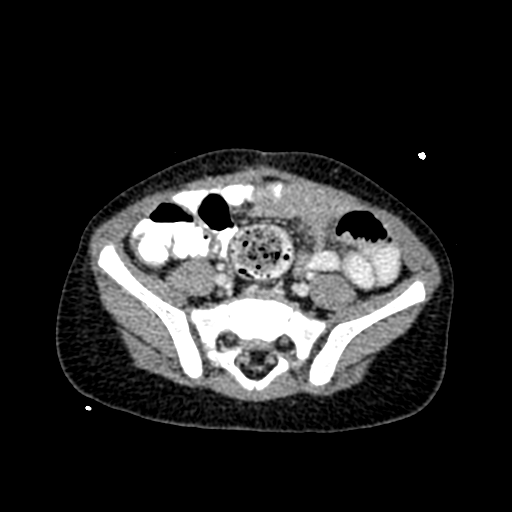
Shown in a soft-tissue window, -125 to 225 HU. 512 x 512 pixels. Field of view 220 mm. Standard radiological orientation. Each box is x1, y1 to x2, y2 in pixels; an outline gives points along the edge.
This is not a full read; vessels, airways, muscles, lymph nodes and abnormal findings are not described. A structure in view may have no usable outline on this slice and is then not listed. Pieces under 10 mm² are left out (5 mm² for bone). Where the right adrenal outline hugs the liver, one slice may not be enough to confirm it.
Axial CT image, 2-year-old male, with intravenous contrast.
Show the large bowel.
Outline [161, 199, 172, 200, 190, 211, 213, 236, 209, 255, 169, 261, 157, 269, 146, 267, 135, 258, 129, 247, 130, 233, 146, 210]; outline [260, 222, 280, 226, 288, 233, 294, 246, 294, 261, 284, 275, 275, 279, 245, 280, 240, 278, 232, 267, 229, 258, 230, 240, 242, 226].
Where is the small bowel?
Outline [269, 180, 305, 186, 358, 204, 376, 214, 397, 246, 401, 270, 396, 280, 385, 287, 362, 290, 339, 271, 309, 271, 294, 278, 292, 271, 297, 251, 300, 248, 312, 253, 313, 235, 305, 223, 281, 216, 249, 218, 236, 213, 234, 217, 238, 227, 227, 244, 229, 264, 226, 265, 214, 254, 214, 234, 187, 206, 172, 197, 179, 190].
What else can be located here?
Bone: outline [109, 245, 113, 246, 124, 266, 140, 284, 162, 301, 184, 313, 189, 334, 201, 362, 200, 375, 191, 377, 186, 373, 180, 362, 172, 336, 161, 318, 99, 265, 100, 253]; outline [245, 298, 274, 300, 310, 320, 324, 324, 303, 359, 298, 357, 296, 344, 286, 333, 269, 341, 260, 338, 243, 339, 230, 329, 221, 330, 216, 335, 212, 348, 221, 354, 238, 348, 233, 364, 249, 380, 263, 379, 281, 357, 287, 362, 287, 368, 261, 389, 244, 387, 232, 373, 208, 356, 211, 349, 202, 340, 191, 318, 194, 310, 209, 310]; outline [416, 281, 421, 282, 423, 285, 425, 294, 421, 301, 391, 313, 361, 330, 346, 344, 328, 381, 319, 385, 310, 381, 312, 364, 326, 344, 332, 330, 337, 325, 378, 310, 401, 295]
Body surface (skin): outline [226, 148, 304, 151, 343, 162, 395, 196, 435, 233, 451, 266, 453, 302, 444, 375, 436, 393, 423, 408, 390, 423, 339, 432, 268, 433, 205, 429, 152, 421, 108, 407, 88, 398, 69, 381, 56, 350, 56, 317, 68, 269, 90, 220, 115, 196, 144, 178, 187, 158]